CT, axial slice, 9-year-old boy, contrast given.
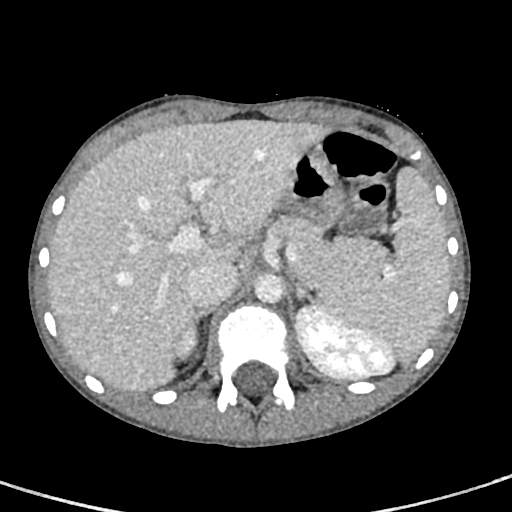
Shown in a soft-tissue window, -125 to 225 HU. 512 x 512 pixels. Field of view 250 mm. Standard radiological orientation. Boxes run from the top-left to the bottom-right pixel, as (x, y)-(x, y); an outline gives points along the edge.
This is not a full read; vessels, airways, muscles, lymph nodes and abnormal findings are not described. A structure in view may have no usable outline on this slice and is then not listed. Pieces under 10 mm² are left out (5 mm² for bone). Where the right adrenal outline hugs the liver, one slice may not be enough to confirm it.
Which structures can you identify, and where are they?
Spinal canal: outline (247, 362) (258, 362) (266, 365) (271, 370) (271, 384) (268, 389) (261, 395) (247, 395) (242, 392) (236, 384) (235, 374) (239, 367)
Liver: outline (244, 121) (319, 124) (327, 126) (329, 131) (309, 145) (295, 162) (275, 205) (253, 237) (252, 263) (241, 269) (224, 259) (209, 259) (198, 263) (187, 275) (185, 286) (194, 310) (191, 322) (172, 343) (176, 371) (169, 382) (151, 389) (132, 391) (85, 370) (64, 347) (48, 289) (54, 234) (78, 182) (107, 154) (141, 136) (174, 127)
Spleen: outline (407, 166) (414, 167) (422, 175) (439, 207) (446, 234) (449, 289) (445, 311) (427, 345) (414, 361) (403, 367) (387, 339) (337, 318) (318, 304) (316, 296) (323, 284) (381, 281) (396, 274) (397, 255) (393, 241) (405, 221) (398, 209) (397, 178) (400, 170)
Stomach: outline (308, 150) (316, 153) (322, 159) (345, 194) (344, 211) (327, 229) (310, 219) (275, 210) (294, 167)
Pancreas: outline (284, 216) (314, 223) (327, 243) (346, 237) (377, 242) (388, 252) (381, 276) (369, 280) (316, 283) (301, 280) (293, 272) (298, 262) (295, 248) (289, 242) (271, 237) (266, 232) (276, 220)
Large intestine: outline (335, 130) (366, 136) (397, 155) (398, 160) (386, 178) (390, 186) (390, 197) (387, 232) (384, 235) (354, 235) (337, 230) (338, 221) (347, 210) (348, 198) (338, 176) (326, 162) (321, 147) (321, 141)
Right adrenal gland: (180, 360)-(197, 373); (194, 314)-(200, 323); outline (205, 318) (207, 318) (206, 342) (203, 349) (200, 352) (196, 353) (204, 341)
Left adrenal gland: (295, 288)-(313, 302)
Right kidney: outline (189, 326) (193, 326) (195, 328) (197, 333) (197, 342) (192, 352) (187, 357) (181, 358) (176, 354) (174, 347) (182, 332)
Left kidney: outline (311, 304) (343, 324) (388, 342) (394, 354) (393, 368) (387, 373) (373, 374) (362, 380) (344, 380) (315, 367) (306, 355) (296, 332) (297, 312) (301, 307)
Bones: (39, 248)-(49, 266); (44, 312)-(56, 335); (52, 196)-(64, 214); (85, 376)-(103, 392); (153, 391)-(175, 404); outline (244, 306) (265, 309) (275, 314) (283, 323) (285, 335) (282, 351) (287, 356) (283, 366) (294, 400) (289, 409) (283, 401) (277, 403) (278, 398) (273, 393) (279, 372) (258, 359) (249, 359) (232, 372) (230, 379) (237, 391) (236, 401) (234, 404) (228, 402) (223, 411) (218, 408) (217, 402) (223, 383) (221, 362) (224, 357) (218, 332) (228, 315); (349, 382)-(374, 393); (411, 151)-(420, 159); (416, 349)-(433, 368); (436, 186)-(446, 204); (447, 237)-(458, 254); (448, 291)-(457, 312)
Skin surface: outline (171, 94) (194, 94) (233, 102) (264, 102) (296, 96) (343, 98) (390, 112) (422, 138) (457, 200) (469, 251) (470, 281) (465, 315) (450, 351) (436, 371) (413, 393) (383, 413) (332, 435) (263, 447) (230, 447) (177, 440) (127, 423) (93, 404) (59, 372) (39, 337) (28, 293) (30, 250) (44, 202) (74, 154) (96, 130) (138, 104)